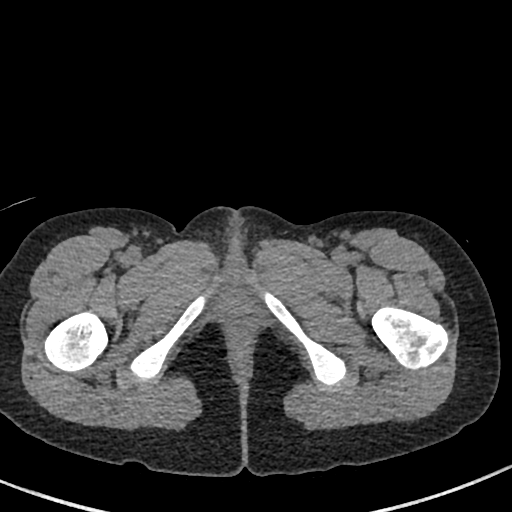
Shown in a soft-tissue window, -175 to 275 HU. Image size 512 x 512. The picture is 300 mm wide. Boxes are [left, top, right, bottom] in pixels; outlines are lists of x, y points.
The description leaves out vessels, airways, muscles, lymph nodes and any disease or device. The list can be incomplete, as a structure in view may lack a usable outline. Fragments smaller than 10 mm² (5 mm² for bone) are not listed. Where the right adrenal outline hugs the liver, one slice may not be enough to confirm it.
Axial CT, girl aged 14.
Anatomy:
Right proximal femur: outline 80,312 90,312 100,319 106,330 108,342 99,355 86,367 76,371 63,370 49,360 44,351 44,342 56,326; 9.6 cm²
Left proximal femur: outline 384,306 418,314 442,326 447,332 448,340 441,355 426,367 407,368 403,366 377,335 371,324 372,316; 11.2 cm²
Other bones: outline 201,296 204,300 201,310 169,348 157,373 148,378 142,378 136,374 131,368 133,361 142,352 161,340 176,324 188,307; outline 266,293 272,295 282,304 309,339 319,344 343,362 345,373 341,379 335,383 327,384 317,378 312,361 304,344 270,309 265,300
Skin surface: outline 245,206 262,208 297,223 316,222 346,212 391,210 421,216 448,233 478,271 497,323 499,378 493,398 481,416 439,443 376,463 297,475 239,473 228,477 201,477 161,473 130,463 111,464 80,457 27,434 1,415 0,271 33,229 55,216 91,208 142,210 181,225 210,208